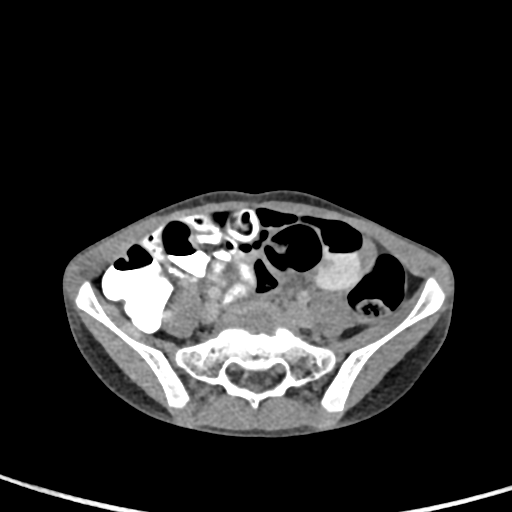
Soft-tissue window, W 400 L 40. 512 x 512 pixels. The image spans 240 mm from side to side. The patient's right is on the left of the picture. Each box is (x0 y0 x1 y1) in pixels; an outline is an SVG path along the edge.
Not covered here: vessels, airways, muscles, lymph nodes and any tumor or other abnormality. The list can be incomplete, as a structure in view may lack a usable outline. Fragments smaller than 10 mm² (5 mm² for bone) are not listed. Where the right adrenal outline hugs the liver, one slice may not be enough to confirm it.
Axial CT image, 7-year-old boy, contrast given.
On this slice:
[{"structure": "small bowel", "location": ["outline M250 206L338 218L365 234L374 243L375 254L346 289L320 287L313 277L325 257L322 236L309 223H289L271 233L251 260L249 293L222 307L224 288L221 285L206 279L179 285V280L188 279L191 275L176 265L161 263L140 241L142 236L175 217Z"]},
{"structure": "large bowel", "location": ["outline M132 242L141 244L149 251L172 285L171 294L161 311V324L152 333L139 329L125 312L123 303L108 299L102 289V278L106 269Z", "(168 267 188 277)", "outline M295 223L309 225L316 230L323 245L321 261L308 273L300 274L297 281L286 283L275 293L253 294L251 292L254 281L251 269L253 260L260 254L265 242L275 232Z", "outline M381 251L391 252L404 265L407 272L405 297L399 308L392 314L378 321L363 324L357 321L348 310L345 296Z"]},
{"structure": "bone", "location": ["outline M86 282L89 284L104 313L116 327L137 342L162 353L188 396L187 401L181 407L169 405L164 389L157 376L136 350L102 322L78 307L76 298L80 288Z", "outline M278 328L286 329L310 346L329 350L335 361L329 370L313 381L291 385L279 396L268 395L260 399L256 407L252 405L253 399L232 395L221 384L194 379L176 361L179 350L202 344L227 329L273 336Z with a hole M234 361L252 369L266 368L279 362L288 372L275 389L255 394L236 387L227 379L224 369Z", "outline M430 278L434 279L444 295L441 305L434 312L399 331L369 356L352 382L341 410L329 411L325 408L322 400L342 364L354 351L381 339L402 323L415 307Z"]},
{"structure": "body surface (skin)", "location": ["outline M219 191L308 194L415 241L446 262L453 277L449 327L440 348L404 395L376 415L337 429L289 437H239L188 429L151 417L126 403L97 377L81 354L68 322L63 293L68 265L88 246L145 216L183 200Z"]}]